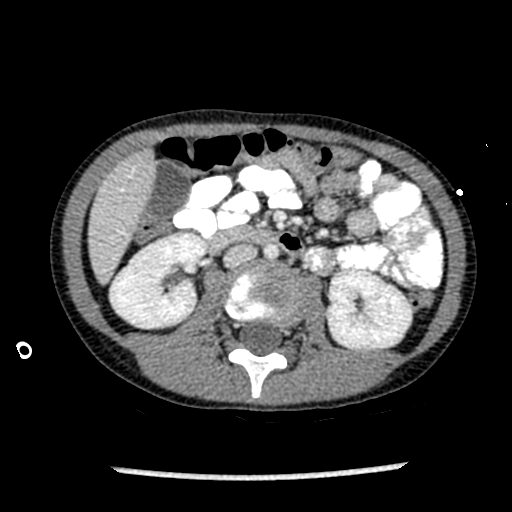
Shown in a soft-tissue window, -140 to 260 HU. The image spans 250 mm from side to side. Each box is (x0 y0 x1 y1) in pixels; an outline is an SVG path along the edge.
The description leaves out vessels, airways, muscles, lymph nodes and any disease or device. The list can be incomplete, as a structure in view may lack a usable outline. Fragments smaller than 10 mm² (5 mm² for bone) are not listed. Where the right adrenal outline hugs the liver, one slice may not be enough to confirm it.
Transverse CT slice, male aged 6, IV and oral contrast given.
Outlined structures:
Liver at outline M145 150H150L155 157L152 191L112 276L101 284L92 265L89 246L94 200L102 183L124 158Z. Gallbladder at outline M158 160H166L175 164L191 181V193L189 198L168 221L163 223H158L142 217L156 184V162Z. The pancreas is at outline M246 224L256 225L263 228L273 237L274 240L265 245H260L245 240H238L228 244L216 254H214L210 250L209 240L212 236L224 230Z. Small bowel at outline M356 162H370L405 172L429 201L439 223L443 244L442 273L436 286L416 287L401 273L392 276L376 268L343 269L331 275L317 273L300 260L308 247L300 235L287 229L274 230L255 221L234 223L211 237L172 221L188 203L200 177L229 167L261 164L305 173L330 174Z. The large bowel is at outline M258 128H277L307 142H338L361 153L352 161L328 171L261 160H241L213 169L192 171L159 151L160 142L169 135L205 137L249 132Z; outline M415 290H429L433 296V301L431 305L426 309L418 312H414L412 310L407 298L408 294Z. Right kidney at outline M184 232L202 240L204 255L189 270L174 273L167 284L170 288L183 285L192 287L196 300L191 311L177 323L160 329L131 324L113 306L111 287L114 281L141 248Z. Left kidney at outline M345 272L375 274L400 292L409 308L410 318L407 329L396 343L386 347L356 348L335 341L327 322V308L333 297L330 281L335 275Z. Bone: (225 303 264 319); outline M239 348L246 349L255 356L259 357L266 356L275 352L282 355L286 359V366L284 368H274L270 370L265 376L261 383V390L258 397L252 396V384L247 370L241 364L231 361L228 357L232 351Z; (231 274 251 300). Body surface (skin): outline M193 109L309 113L340 118L409 145L448 179L463 202L473 232L475 288L460 329L425 373L392 393L335 409L285 412L206 410L177 405L143 391L113 373L89 351L70 323L52 277L50 232L60 196L82 161L116 132L147 118Z.